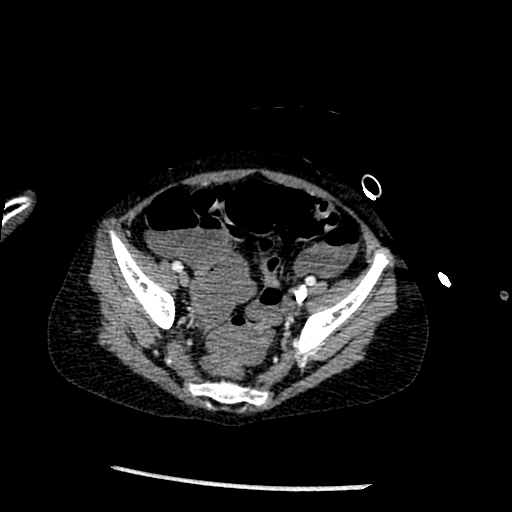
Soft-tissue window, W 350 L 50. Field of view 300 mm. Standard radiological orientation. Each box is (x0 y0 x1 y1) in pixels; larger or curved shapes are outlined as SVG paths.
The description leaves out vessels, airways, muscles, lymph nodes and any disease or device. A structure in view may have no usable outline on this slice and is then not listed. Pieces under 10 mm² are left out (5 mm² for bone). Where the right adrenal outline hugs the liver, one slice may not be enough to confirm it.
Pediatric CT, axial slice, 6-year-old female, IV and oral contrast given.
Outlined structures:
Large intestine: outline M250 177L296 186L315 196L331 198L340 214L339 223L354 224L361 234L359 247L347 268L331 278H320L312 273L299 275L292 267L298 253L315 241H301L289 246L276 244L282 257L279 271L281 288L286 291L295 284L298 287L293 295V308L282 317L283 324L276 330L265 357L256 365H246L207 351L205 338L217 326L205 327L194 319L190 297L194 278L191 267L180 259L157 255L144 243L145 210L150 200L166 188L185 186L195 215H209L221 223L233 247L245 259L249 277L257 286L253 296L240 301L217 325L225 323L237 312L242 313L263 289L259 247L253 235L228 219L224 207L228 195Z
Small intestine: outline M220 184H228L231 186L222 201L221 210L226 219L243 234V239L235 238L231 234L223 220L218 215L209 212H203L200 214L196 211L194 207L192 197L193 190L199 188H211Z
Rectum: (201 355 244 379)
Skeleton: outline M112 233L124 245L142 273L171 296L174 303V317L168 328L159 326L151 318L125 280L112 246Z; (190 383 267 404); outline M379 253L383 254L388 261L362 302L319 344L306 352H300L299 338L308 318L319 311L333 307L347 297L359 285L372 266L376 254Z
Outer skin contour: outline M232 150H263L296 156L320 166L363 192L393 238L417 285L427 315L429 332L425 353L417 374L408 385L396 393L362 405L245 425H220L195 419L158 417L119 405L77 387L54 366L46 341L50 309L80 243L96 220L155 176L190 160Z